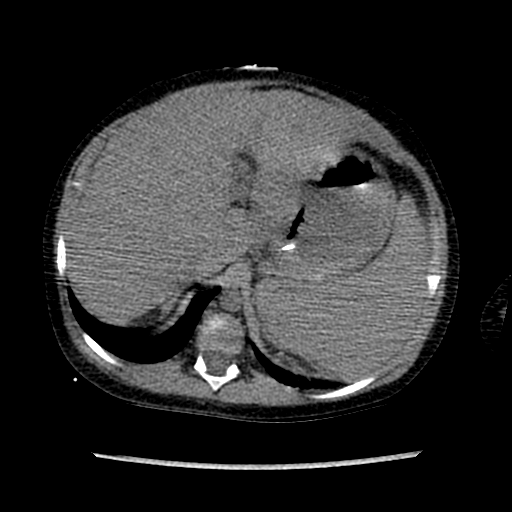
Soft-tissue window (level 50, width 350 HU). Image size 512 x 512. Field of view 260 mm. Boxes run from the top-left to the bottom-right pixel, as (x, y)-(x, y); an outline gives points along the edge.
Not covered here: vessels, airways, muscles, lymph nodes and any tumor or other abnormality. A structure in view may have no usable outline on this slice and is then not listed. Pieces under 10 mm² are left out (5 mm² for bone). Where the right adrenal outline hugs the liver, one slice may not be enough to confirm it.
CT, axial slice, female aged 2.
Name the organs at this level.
Vertebral canal, right lung, left lung, liver, spleen, stomach and right adrenal.
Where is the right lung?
Outline (208, 290) (216, 290) (216, 293) (201, 312) (186, 343) (171, 356) (159, 361) (132, 361) (108, 350) (81, 326) (70, 304) (70, 295) (72, 295) (79, 305) (98, 322) (116, 328) (135, 330) (144, 339) (148, 339) (169, 330) (186, 313) (193, 298) (198, 293).
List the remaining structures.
Vertebral canal: (204, 349)-(228, 372)
Left lung: outline (256, 349) (274, 364) (285, 370) (308, 379) (328, 381) (331, 382) (333, 385) (329, 387) (301, 388) (298, 386) (292, 386) (282, 383) (272, 377) (265, 370) (256, 357)
Liver: outline (232, 88) (255, 91) (288, 89) (325, 100) (373, 129) (400, 160) (388, 157) (365, 142) (345, 145) (305, 179) (292, 206) (278, 221) (261, 252) (240, 257) (215, 274) (180, 283) (138, 317) (122, 322) (98, 319) (81, 304) (72, 288) (66, 234) (106, 140) (127, 121) (175, 97)
Spleen: outline (405, 191) (413, 197) (423, 216) (429, 236) (430, 258) (423, 309) (404, 346) (368, 375) (347, 382) (270, 341) (252, 299) (257, 281) (262, 277) (277, 276) (321, 282) (359, 273) (388, 242) (399, 213) (400, 198)
Stomach: outline (351, 146) (376, 156) (391, 179) (396, 214) (384, 244) (365, 265) (340, 277) (307, 279) (279, 273) (266, 251) (274, 232) (297, 204) (307, 181)
Right adrenal: outline (184, 286) (167, 313) (159, 320) (151, 323) (156, 319) (159, 311) (156, 310) (151, 312)
Bone: (57, 239)-(65, 271); outline (85, 335) (94, 341) (113, 362) (106, 360) (94, 351) (86, 342); outline (199, 357) (201, 357) (205, 366) (204, 373) (209, 376) (219, 378) (223, 377) (227, 374) (228, 368) (232, 365) (235, 365) (238, 371) (233, 377) (223, 382) (215, 389) (194, 367); outline (367, 379) (372, 379) (364, 386) (352, 392) (331, 397) (320, 397) (341, 390) (356, 382); (428, 276)-(439, 289)
Body surface (skin): outline (240, 65) (271, 66) (314, 76) (382, 103) (414, 130) (443, 184) (455, 219) (459, 245) (455, 304) (443, 338) (425, 366) (405, 387) (382, 401) (338, 413) (274, 423) (142, 407) (121, 401) (90, 383) (74, 369) (58, 344) (46, 299) (42, 239) (50, 197) (65, 162) (98, 122) (146, 86) (195, 70); (481, 291)-(507, 337)